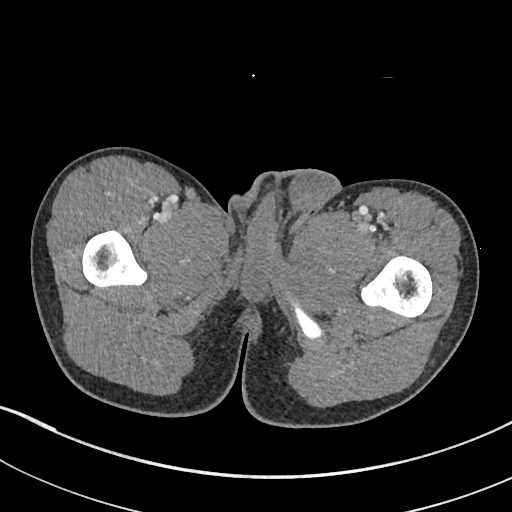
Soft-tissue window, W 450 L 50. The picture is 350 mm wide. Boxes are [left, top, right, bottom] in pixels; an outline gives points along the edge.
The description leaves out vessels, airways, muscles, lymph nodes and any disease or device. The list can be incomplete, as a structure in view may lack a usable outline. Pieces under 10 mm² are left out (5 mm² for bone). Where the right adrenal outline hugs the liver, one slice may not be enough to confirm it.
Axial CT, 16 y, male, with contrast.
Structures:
- Gonads: outline 268,171 272,174 260,184 257,195 250,208 245,212 238,212 234,210 230,202 230,198 235,194 244,196 252,187 255,178 258,175; [287, 168, 341, 212]
- Upper right femur: outline 110,230 117,231 129,244 135,261 146,272 143,283 98,287 84,276 82,255 87,242 94,236
- Upper left femur: outline 400,255 421,263 431,278 431,298 424,311 418,316 400,315 381,305 369,306 361,297 362,288 376,277 390,260
- Remaining bones: outline 297,309 302,311 317,325 320,330 319,335 316,337 309,337 305,334 298,320 296,313
- Body surface (skin): outline 109,147 135,148 158,156 194,177 219,202 228,201 234,192 244,191 260,173 301,168 334,174 347,184 405,179 439,190 455,203 465,217 479,262 475,307 463,338 444,366 413,397 376,417 350,425 299,428 265,423 248,410 235,389 212,408 181,417 137,413 95,399 66,376 50,348 34,299 30,242 36,214 56,176 77,158